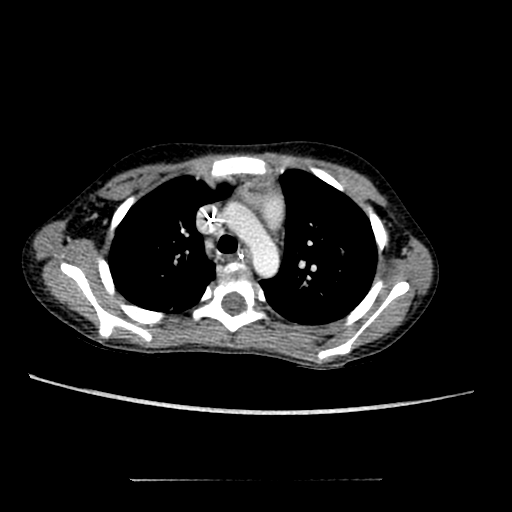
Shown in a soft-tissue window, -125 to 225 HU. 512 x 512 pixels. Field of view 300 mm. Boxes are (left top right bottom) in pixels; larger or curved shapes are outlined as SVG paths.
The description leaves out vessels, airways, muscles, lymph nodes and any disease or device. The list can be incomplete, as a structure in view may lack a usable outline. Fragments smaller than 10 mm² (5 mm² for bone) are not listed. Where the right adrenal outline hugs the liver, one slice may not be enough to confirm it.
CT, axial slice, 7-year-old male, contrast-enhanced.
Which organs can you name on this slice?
Spinal canal, right lung, left lung and esophagus.
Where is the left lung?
Outline M289 170L306 172L349 198L367 218L375 242V271L367 292L346 314L326 323H299L286 318L268 302L260 283L274 277L282 264L287 207L281 177Z with a hole M300 259L306 261L303 270L297 266Z.
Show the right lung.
Outline M184 176L203 182L211 190L222 185L230 188L223 198L205 203L195 212V228L203 240L204 255L215 266V275L191 306L180 311L172 307L166 311L148 309L130 301L116 287L109 262L112 242L120 223L137 202L166 182Z with a hole M180 224L189 232L187 238L179 232Z.
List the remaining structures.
- Spinal canal: outline M231 292L239 294L244 300L243 311L240 314L232 315L224 311L222 299L226 294Z
- Esophagus: (226 248 250 264)
- Bones: outline M63 263L75 266L81 270L87 280L89 288L95 300L102 309L109 314L145 330L151 336V338L148 341L130 329L117 325H115L111 329L109 335L103 336L100 333V321L95 308L86 297L77 282L62 271L61 265Z; outline M101 260L107 264L113 285L112 293H110L106 289L100 276L99 262Z; (112 198 133 227); outline M123 305L134 306L144 310L156 312L159 313L161 316L157 321L153 323H141L130 317L122 308Z; outline M241 280H245L251 285L254 296V302L251 308L255 312L262 314L261 317L246 323L233 331L228 329L218 319L213 317L204 315L198 318L194 317V312L196 310L206 306L212 301L214 298V290L218 286L222 283L226 284L232 281L237 282Z with a hole M233 290L239 292L245 298L248 309L245 312L232 317L221 308L220 302L222 297L227 292Z; (202 287 211 299); outline M233 157H248L261 160L264 163L265 171L263 173L239 172L225 175L212 174L213 165L215 162Z; (225 263 243 271); (257 290 266 301); outline M313 168L321 170L331 176L342 188L339 189L320 178L314 173L312 170Z; outline M402 281L407 283L408 289L404 293L395 297L361 331L352 342L350 349L346 353H335L322 358L318 356L320 352L340 346L351 339L377 311L385 301L393 287L397 283Z; outline M378 282L381 283V287L368 310L361 317L351 323H348V318L351 313Z; outline M370 213L378 218L385 232L386 239L382 248H380L376 240L370 220Z
- Skin surface: outline M299 140L339 146L370 163L394 190L435 253L438 278L430 302L417 320L383 351L331 369L301 367L281 359L253 355L122 353L102 347L62 323L40 303L28 286L22 270V251L30 235L110 166L132 152L170 142L262 144Z